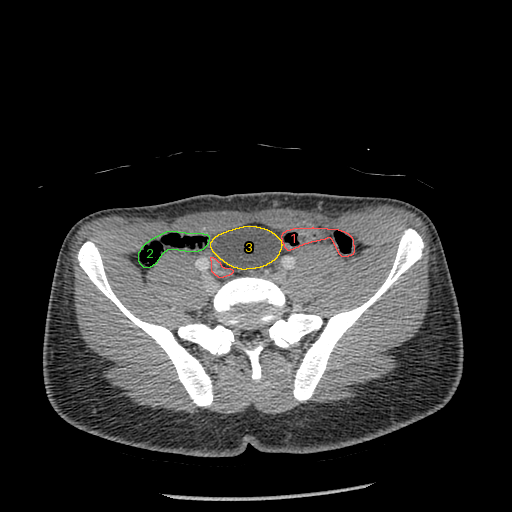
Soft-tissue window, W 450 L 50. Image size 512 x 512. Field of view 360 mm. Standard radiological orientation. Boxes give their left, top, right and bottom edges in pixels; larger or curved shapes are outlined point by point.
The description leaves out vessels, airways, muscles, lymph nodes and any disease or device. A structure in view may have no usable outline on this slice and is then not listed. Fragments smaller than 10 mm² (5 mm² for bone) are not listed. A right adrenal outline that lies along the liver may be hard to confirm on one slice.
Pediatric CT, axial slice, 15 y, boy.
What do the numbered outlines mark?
1: large intestine
2: small intestine
3: urinary bladder
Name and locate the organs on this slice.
The small intestine is at outline (166, 231) (203, 233) (209, 236) (209, 240) (207, 245) (198, 251) (168, 249) (161, 255) (155, 264) (150, 267) (143, 267) (138, 261) (138, 252) (141, 247) (150, 239). Large intestine: outline (210, 257) (215, 258) (220, 262) (223, 267) (232, 269) (233, 272) (229, 275) (218, 277) (211, 271); outline (312, 227) (338, 229) (348, 233) (353, 239) (353, 254) (348, 256) (341, 256) (329, 237) (305, 243) (290, 250) (287, 250) (284, 247) (281, 238) (283, 232) (293, 228). Urinary bladder: left=210, top=226, right=282, bottom=269. The skeleton is at outline (87, 242) (92, 243) (97, 249) (109, 286) (122, 305) (140, 320) (166, 328) (177, 343) (201, 365) (211, 384) (213, 397) (208, 405) (198, 405) (194, 402) (178, 378) (176, 369) (166, 352) (150, 335) (125, 315) (89, 278) (78, 259) (81, 247); left=178, top=324, right=233, bottom=354; left=214, top=278, right=285, bottom=311; left=249, top=347, right=261, bottom=379; left=269, top=314, right=321, bottom=347; outline (409, 229) (414, 230) (423, 242) (421, 256) (342, 334) (329, 354) (326, 367) (311, 395) (303, 400) (297, 399) (294, 396) (294, 382) (306, 353) (333, 316) (361, 306) (382, 286) (393, 266) (400, 240). Outer skin contour: outline (255, 192) (315, 192) (391, 198) (410, 204) (426, 215) (437, 232) (445, 255) (461, 321) (463, 365) (461, 378) (451, 398) (435, 413) (393, 433) (342, 449) (307, 454) (267, 453) (257, 449) (248, 449) (230, 457) (159, 453) (102, 439) (63, 419) (46, 393) (42, 350) (56, 262) (73, 226) (101, 210) (132, 209) (204, 194).